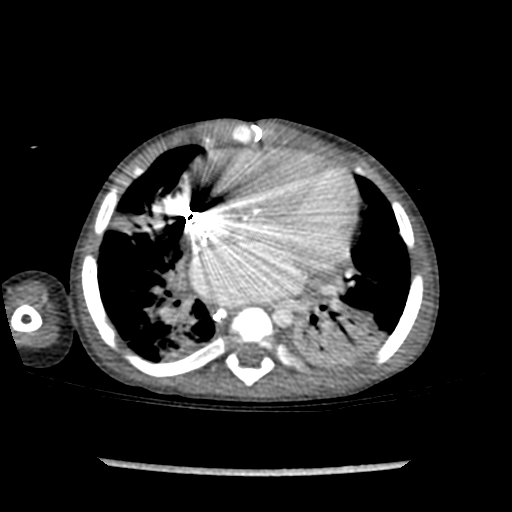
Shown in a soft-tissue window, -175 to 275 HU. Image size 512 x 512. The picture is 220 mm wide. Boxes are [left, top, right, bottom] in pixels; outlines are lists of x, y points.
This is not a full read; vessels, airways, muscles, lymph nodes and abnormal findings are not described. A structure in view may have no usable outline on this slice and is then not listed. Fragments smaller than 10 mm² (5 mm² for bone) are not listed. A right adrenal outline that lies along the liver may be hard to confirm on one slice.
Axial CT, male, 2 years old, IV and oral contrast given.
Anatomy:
Spinal canal at [238, 343, 263, 365]. Right lung at outline 110,231 126,235 135,246 134,236 137,234 145,235 154,244 166,242 173,234 177,235 177,253 171,247 161,254 167,268 145,270 159,280 146,290 151,303 141,311 150,324 160,324 166,328 150,344 156,350 155,359 140,354 132,347 133,337 124,338 121,335 104,306 98,282 98,261 104,237; outline 183,146 197,146 199,151 179,174 177,182 168,190 165,190 165,187 161,185 148,199 143,201 142,210 140,212 135,213 121,209 120,201 126,191 148,170 156,159 169,150; [193, 301, 213, 339]. Left lung at outline 358,178 373,184 389,203 397,224 397,233 405,245 409,260 409,287 405,304 391,331 379,325 372,311 355,307 344,298 356,285 356,277 362,274 352,257 368,207 360,191. The heart is at outline 224,146 294,147 325,157 345,168 355,185 356,207 349,248 342,263 317,272 302,290 271,301 226,305 201,295 188,274 190,237 195,225 220,208 229,197 229,187 210,158 212,149. The esophagus is at [212, 307, 228, 322]. Skeleton at [12, 304, 41, 332]; outline 87,256 90,256 95,262 99,298 104,312 104,320 114,334 113,346 108,344 102,338 86,304 82,287 82,269 84,260; [95, 189, 116, 233]; outline 218,338 221,338 224,342 224,350 222,353 199,367 175,375 151,375 136,367 127,357 135,356 151,364 174,362 201,350 207,344; outline 231,354 235,355 238,361 237,364 241,368 258,369 262,366 261,363 266,357 272,361 273,366 269,371 250,385 247,385 228,366 226,360; [232, 307, 272, 347]; [233, 126, 250, 142]; [278, 345, 292, 364]; outline 417,276 419,276 422,281 422,297 420,307 414,322 407,335 393,354 385,361 379,362 378,353 395,330 404,312 412,283; [393, 202, 413, 246]. The outer skin contour is at outline 218,118 289,120 344,138 374,158 405,191 421,215 433,246 439,280 439,301 433,330 425,348 410,365 364,395 344,400 201,400 157,393 110,378 89,357 77,337 73,339 68,353 47,367 29,363 20,352 1,306 4,302 1,286 24,272 50,274 67,286 72,257 90,209 120,163 161,134.